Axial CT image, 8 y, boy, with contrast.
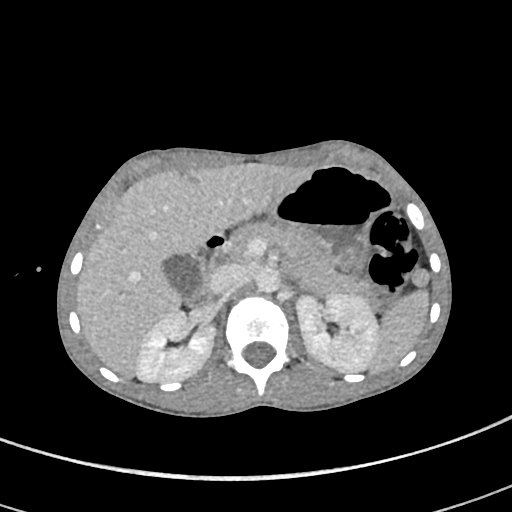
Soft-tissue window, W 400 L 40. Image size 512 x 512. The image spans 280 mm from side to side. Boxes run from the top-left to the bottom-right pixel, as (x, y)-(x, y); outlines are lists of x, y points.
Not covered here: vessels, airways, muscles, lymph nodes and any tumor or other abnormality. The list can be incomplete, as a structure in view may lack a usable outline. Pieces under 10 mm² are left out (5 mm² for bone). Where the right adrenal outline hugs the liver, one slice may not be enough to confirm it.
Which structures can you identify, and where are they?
Spinal canal: (245, 342)-(273, 366). The liver is at outline (250, 162) (315, 167) (255, 215) (211, 232) (190, 251) (173, 251) (161, 260) (161, 274) (182, 299) (181, 302) (176, 309) (160, 316) (142, 335) (132, 359) (134, 376) (127, 380) (120, 377) (96, 357) (84, 335) (77, 290) (90, 248) (116, 215) (123, 192) (134, 182) (165, 170). Gallbladder: (162, 252)-(202, 297). Spleen: outline (421, 267) (427, 270) (430, 279) (426, 286) (429, 310) (425, 325) (413, 345) (394, 365) (385, 371) (371, 375) (368, 368) (380, 345) (382, 314) (391, 304) (419, 288) (412, 282) (411, 276) (416, 269). Stomach at outline (327, 164) (342, 164) (359, 170) (380, 181) (394, 195) (394, 204) (377, 212) (367, 225) (366, 259) (357, 272) (338, 269) (315, 242) (289, 227) (268, 220) (263, 213) (268, 205) (311, 172). Pancreas: outline (252, 221) (264, 221) (280, 226) (311, 241) (337, 271) (357, 276) (365, 281) (368, 286) (368, 298) (351, 292) (329, 292) (323, 297) (318, 297) (305, 291) (293, 281) (292, 266) (287, 255) (280, 249) (268, 247) (269, 241) (261, 236) (254, 236) (245, 244) (241, 254) (247, 258) (245, 262) (218, 261) (220, 251) (230, 234) (236, 228). Duodenum: outline (215, 232) (221, 232) (224, 235) (225, 239) (217, 252) (213, 269) (209, 278) (209, 283) (214, 300) (210, 304) (189, 307) (184, 303) (184, 298) (192, 299) (197, 297) (201, 294) (204, 287) (204, 270) (200, 261) (193, 252) (204, 239). Large intestine: outline (391, 208) (399, 210) (408, 219) (414, 241) (422, 256) (409, 275) (405, 291) (377, 315) (370, 304) (370, 285) (364, 278) (369, 256) (368, 228) (375, 216). Right kidney at outline (176, 310) (182, 310) (186, 314) (190, 328) (181, 340) (167, 340) (164, 346) (166, 348) (185, 346) (199, 327) (206, 327) (213, 323) (216, 327) (216, 335) (211, 355) (197, 372) (181, 381) (143, 382) (135, 372) (135, 358) (140, 343) (157, 321). Left kidney at outline (334, 293) (363, 297) (379, 326) (377, 349) (363, 371) (338, 372) (313, 359) (304, 346) (295, 306) (297, 298) (301, 294) (308, 294) (324, 306) (325, 297). Bones: (70, 313)-(79, 331); (71, 254)-(81, 273); (101, 368)-(116, 381); (162, 383)-(178, 390); outline (246, 298) (263, 298) (271, 302) (281, 310) (287, 323) (286, 360) (278, 370) (268, 376) (262, 392) (259, 392) (251, 376) (239, 372) (230, 363) (233, 354) (226, 335) (228, 317) (232, 309) with a hole (252, 341) (266, 341) (276, 350) (275, 357) (261, 369) (252, 367) (241, 355) (242, 348); (346, 374)-(361, 381); (401, 352)-(414, 365); (408, 204)-(423, 228); (430, 255)-(439, 270); (430, 305)-(439, 320). Skin surface at outline (326, 140) (360, 144) (384, 158) (423, 201) (443, 241) (451, 274) (449, 316) (437, 348) (412, 377) (366, 399) (320, 411) (290, 411) (261, 406) (217, 417) (182, 417) (121, 399) (99, 387) (76, 366) (66, 351) (58, 326) (56, 294) (60, 270) (86, 211) (125, 162) (143, 152) (162, 148) (207, 148) (254, 154).